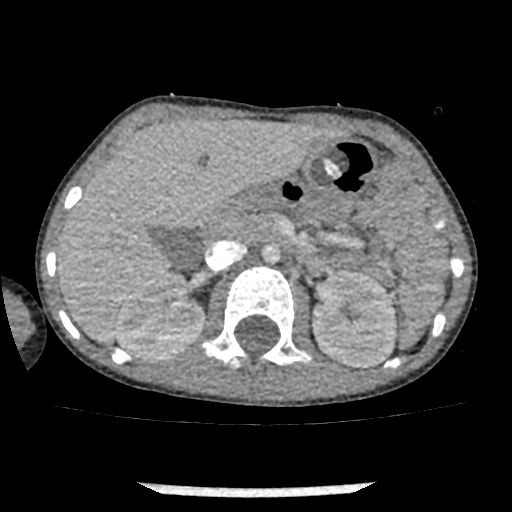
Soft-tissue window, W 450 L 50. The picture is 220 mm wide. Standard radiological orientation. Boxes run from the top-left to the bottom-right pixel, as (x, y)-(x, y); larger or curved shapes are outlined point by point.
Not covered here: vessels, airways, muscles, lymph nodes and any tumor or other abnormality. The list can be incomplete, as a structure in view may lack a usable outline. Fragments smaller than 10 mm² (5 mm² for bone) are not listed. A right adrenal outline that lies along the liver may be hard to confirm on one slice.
Transverse CT slice, boy, 6 years old, IV contrast given.
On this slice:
| Organ or tissue | Where |
|---|---|
| Liver | outline (218, 120) (289, 123) (344, 130) (350, 135) (318, 140) (292, 173) (259, 181) (234, 192) (216, 205) (196, 228) (173, 221) (144, 224) (140, 229) (144, 240) (167, 269) (143, 281) (124, 297) (115, 315) (113, 341) (109, 344) (96, 341) (76, 322) (62, 293) (58, 253) (66, 223) (96, 175) (141, 130) (163, 122) |
| Right kidney | outline (164, 274) (179, 274) (184, 278) (186, 284) (181, 296) (202, 308) (204, 321) (197, 337) (185, 349) (175, 355) (155, 359) (137, 355) (120, 345) (116, 335) (116, 319) (122, 303) (135, 289) |
| Gallbladder | outline (160, 223) (173, 223) (184, 226) (196, 236) (201, 246) (202, 255) (195, 266) (187, 269) (172, 267) (155, 252) (147, 241) (143, 228) (147, 225) |
| Duodenum | outline (270, 181) (277, 182) (275, 191) (283, 206) (266, 209) (267, 217) (288, 237) (320, 260) (323, 265) (320, 275) (314, 275) (294, 254) (277, 243) (248, 244) (232, 238) (207, 239) (203, 235) (204, 221) (218, 206) (250, 187) |
| Vertebral canal | outline (249, 315) (266, 316) (277, 325) (279, 330) (279, 338) (270, 349) (262, 352) (250, 352) (243, 349) (237, 343) (234, 336) (235, 325) (242, 318) |
| Stomach | outline (338, 137) (358, 138) (370, 143) (375, 150) (376, 165) (349, 215) (338, 223) (329, 224) (284, 205) (278, 196) (278, 187) (290, 177) (304, 180) (306, 178) (301, 167) (310, 150) (322, 140) |
| Left kidney | outline (342, 271) (375, 280) (385, 289) (393, 305) (396, 322) (393, 347) (384, 360) (371, 367) (353, 367) (333, 359) (320, 348) (312, 331) (313, 312) (322, 285) (327, 277) |
| Small bowel | outline (370, 193) (403, 201) (426, 219) (445, 241) (449, 267) (440, 305) (402, 313) (391, 287) (365, 273) (335, 266) (335, 254) (350, 253) (369, 260) (391, 277) (396, 277) (394, 257) (380, 247) (371, 229) (352, 220) (356, 204) |
| Large bowel | outline (387, 157) (395, 157) (401, 160) (423, 188) (426, 195) (426, 208) (422, 214) (416, 212) (403, 199) (384, 193) (376, 186) (376, 170) (382, 160); outline (427, 308) (432, 308) (434, 310) (433, 316) (427, 327) (419, 339) (412, 346) (406, 349) (400, 349) (398, 346) (398, 337) (402, 318) (408, 314) |
| Bone | (46, 253)-(55, 273); (60, 313)-(78, 336); (65, 188)-(81, 207); (113, 350)-(128, 363); outline (257, 267) (275, 270) (287, 282) (293, 301) (291, 340) (296, 349) (308, 356) (306, 361) (279, 364) (265, 357) (278, 342) (280, 331) (277, 324) (262, 313) (247, 315) (236, 324) (233, 334) (243, 352) (237, 358) (236, 364) (207, 353) (204, 344) (214, 340) (223, 329) (224, 313) (233, 282) (244, 271); (387, 359)-(398, 366); (433, 315)-(444, 334); (451, 259)-(463, 274) |
| Body surface (skin) | outline (167, 94) (217, 98) (272, 109) (350, 106) (377, 112) (406, 128) (427, 149) (453, 191) (475, 245) (477, 278) (473, 299) (457, 336) (445, 354) (416, 379) (386, 393) (357, 401) (310, 407) (234, 405) (140, 389) (107, 377) (57, 343) (34, 355) (26, 354) (16, 342) (1, 307) (4, 303) (1, 286) (18, 284) (31, 276) (38, 235) (48, 205) (66, 173) (90, 143) (133, 104) |